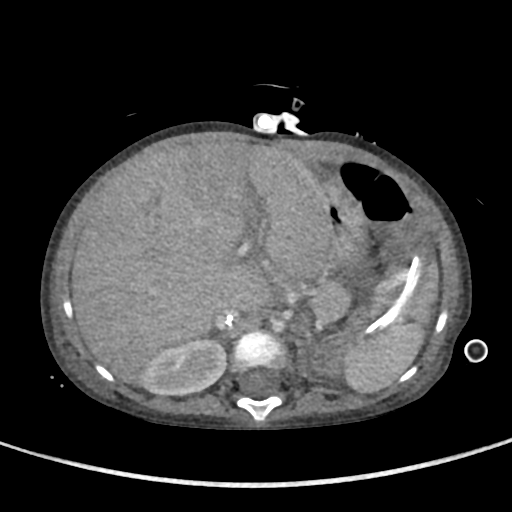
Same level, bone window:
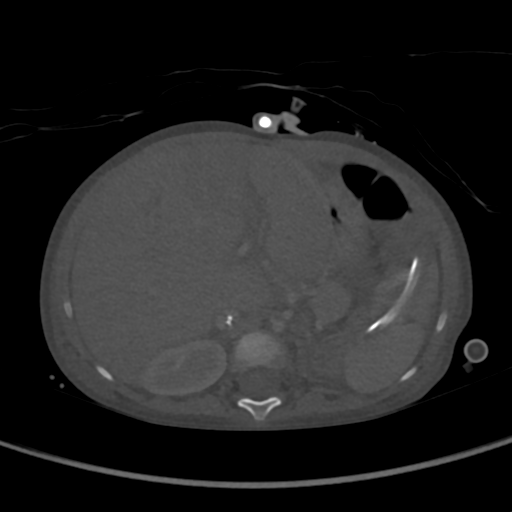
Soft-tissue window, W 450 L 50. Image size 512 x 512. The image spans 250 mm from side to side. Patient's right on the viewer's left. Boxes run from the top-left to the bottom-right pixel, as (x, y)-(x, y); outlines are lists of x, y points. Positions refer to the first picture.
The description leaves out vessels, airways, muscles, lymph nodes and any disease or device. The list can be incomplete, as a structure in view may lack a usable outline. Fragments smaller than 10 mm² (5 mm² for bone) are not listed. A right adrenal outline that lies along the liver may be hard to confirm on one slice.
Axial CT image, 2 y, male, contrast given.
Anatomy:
| Label | Position |
|---|---|
| Vertebral canal | (240, 368)-(276, 398) |
| Liver | outline (226, 143) (275, 149) (298, 169) (319, 202) (328, 230) (328, 249) (323, 267) (315, 280) (303, 281) (279, 268) (265, 255) (262, 249) (266, 237) (264, 212) (256, 196) (246, 187) (243, 233) (233, 258) (249, 262) (261, 270) (269, 288) (270, 305) (257, 313) (224, 307) (219, 309) (205, 336) (188, 339) (157, 352) (142, 367) (137, 384) (130, 385) (93, 355) (80, 334) (72, 289) (72, 268) (80, 235) (106, 185) (133, 164) (166, 148); area 94.2 cm² |
| Spleen | outline (407, 324) (419, 324) (425, 329) (421, 347) (408, 368) (392, 383) (376, 391) (362, 393) (350, 387) (344, 376) (344, 360) (349, 350) (380, 332) (397, 325); area 9.0 cm² |
| Stomach | outline (322, 182) (333, 182) (342, 190) (357, 210) (365, 227) (368, 237) (367, 254) (363, 261) (353, 269) (346, 269) (341, 266) (334, 255) (324, 208) (314, 189) (316, 185); area 6.6 cm² |
| Pancreas | (308, 281)-(349, 324); area 3.0 cm² |
| Small bowel | outline (427, 235) (435, 246) (438, 264) (439, 286) (433, 321) (429, 324) (395, 323) (358, 341) (358, 333) (371, 321) (370, 302) (386, 270) (404, 262); area 10.7 cm² |
| Large bowel | outline (359, 306) (364, 306) (366, 308) (369, 313) (369, 319) (354, 334) (356, 342) (346, 350) (343, 356) (342, 378) (335, 379) (316, 374) (310, 366) (312, 353) (315, 347) (325, 337) (341, 332) (345, 328) (348, 316); outline (347, 159) (367, 162) (393, 177) (407, 194) (421, 220) (420, 240) (408, 255) (395, 265) (384, 264) (380, 242) (334, 175) (337, 166); area 16.5 cm² |
| Right kidney | outline (204, 339) (217, 342) (225, 352) (226, 362) (223, 372) (212, 384) (201, 390) (182, 395) (154, 393) (142, 385) (141, 377) (144, 369) (157, 354) (169, 348); area 8.5 cm² |
| Bone | (64, 302)-(71, 315); (96, 366)-(112, 380); (236, 332)-(277, 364); outline (272, 396) (279, 398) (281, 402) (273, 407) (262, 419) (256, 419) (245, 408) (237, 404) (238, 400) (244, 397) (255, 401) (262, 401); (400, 367)-(415, 380); (436, 313)-(446, 331) |
| Body surface (skin) | outline (190, 122) (234, 122) (278, 137) (315, 132) (353, 134) (386, 150) (432, 186) (451, 211) (465, 244) (471, 273) (471, 307) (453, 345) (447, 368) (430, 389) (400, 409) (352, 423) (297, 429) (202, 429) (154, 423) (111, 409) (81, 391) (62, 372) (48, 346) (40, 311) (44, 257) (60, 213) (80, 185) (121, 150) (159, 130) |